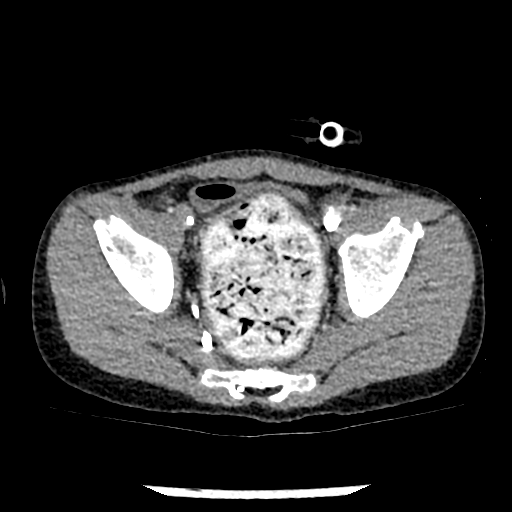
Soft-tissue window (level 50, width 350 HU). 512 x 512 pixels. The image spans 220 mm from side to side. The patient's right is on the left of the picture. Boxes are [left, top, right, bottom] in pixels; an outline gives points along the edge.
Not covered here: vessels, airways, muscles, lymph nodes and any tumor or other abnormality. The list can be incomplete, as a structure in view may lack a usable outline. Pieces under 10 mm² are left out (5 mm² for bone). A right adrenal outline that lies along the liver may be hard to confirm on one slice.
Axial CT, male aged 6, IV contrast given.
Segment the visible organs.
Urinary bladder: outline 212,182 275,183 300,190 306,194 307,199 304,202 301,202 280,190 261,188 242,195 208,214 202,214 194,207 190,198 190,192 196,186
Rectum: outline 263,191 273,192 288,201 316,232 323,250 325,285 315,327 302,350 279,362 249,363 229,355 218,343 208,323 200,290 200,246 204,230 212,218 232,204
Skeleton: outline 112,215 120,218 136,233 160,245 170,257 174,287 172,298 164,310 154,312 143,306 122,285 110,267 93,225 99,219 108,224; outline 260,368 298,376 311,374 315,379 315,385 309,390 291,391 282,400 276,402 269,398 283,388 281,384 260,388 236,383 234,387 243,396 237,399 233,397 224,386 208,386 201,382 202,376 207,369 221,372 245,371 247,369 258,370; outline 394,216 399,218 402,227 414,233 417,239 413,252 392,296 381,308 367,317 358,316 348,303 342,259 338,251 350,236 377,233
Outer skin contour: outline 249,148 278,150 335,167 344,166 418,184 443,195 463,213 475,233 481,253 485,321 477,354 454,385 427,399 379,411 357,415 329,414 289,423 264,423 220,414 158,413 118,405 73,387 48,366 36,342 32,324 32,273 40,238 56,207 69,194 88,184 216,152